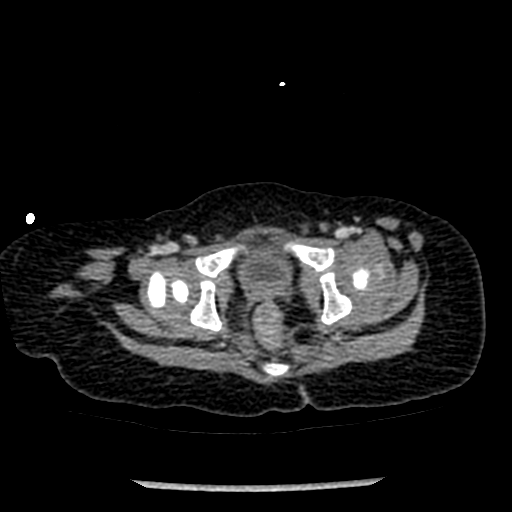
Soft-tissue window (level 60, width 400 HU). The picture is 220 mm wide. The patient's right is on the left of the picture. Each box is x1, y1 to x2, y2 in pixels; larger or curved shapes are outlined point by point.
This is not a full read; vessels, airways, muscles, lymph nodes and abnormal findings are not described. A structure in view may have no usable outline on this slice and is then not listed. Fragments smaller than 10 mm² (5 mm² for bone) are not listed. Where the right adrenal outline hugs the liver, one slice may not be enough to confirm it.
Transverse CT slice, female under 2 years old, with intravenous and oral contrast.
Anatomy:
Bladder: x1=238 y1=250 x2=293 y2=287; area 3.4 cm²
Rectum: x1=253 y1=301 x2=284 y2=348; area 2.2 cm²
Uterus with cervix: x1=242 y1=285 x2=283 y2=299
Head of the right femur: x1=147 y1=270 x2=189 y2=308; area 2.4 cm²
Head of the left femur: x1=352 y1=267 x2=371 y2=288
Remaining bones: outline [205, 280, 209, 280, 214, 285, 213, 302, 215, 306, 215, 311, 221, 322, 221, 327, 217, 331, 197, 326, 193, 324, 190, 320, 190, 314, 192, 310, 200, 301, 202, 291, 200, 283]; outline [230, 248, 234, 248, 235, 251, 229, 263, 215, 277, 210, 277, 199, 271, 195, 263, 198, 258, 203, 258, 221, 250]; x1=265 y1=364 x2=287 y2=375; outline [295, 244, 324, 250, 330, 248, 334, 254, 333, 261, 329, 266, 323, 270, 317, 271, 314, 267, 303, 262, 291, 248, 290, 246]; outline [328, 272, 333, 273, 335, 287, 341, 295, 349, 299, 351, 303, 351, 309, 349, 313, 346, 315, 329, 324, 326, 324, 321, 319, 324, 312, 323, 311, 325, 299, 324, 290, 320, 278]
Body surface (skin): outline [247, 182, 274, 182, 329, 194, 392, 198, 435, 214, 458, 229, 476, 255, 484, 290, 485, 336, 471, 375, 448, 392, 402, 405, 230, 417, 188, 408, 145, 408, 88, 397, 73, 388, 49, 363, 28, 354, 19, 346, 1, 303, 2, 245, 35, 225, 144, 216, 179, 206, 219, 187]